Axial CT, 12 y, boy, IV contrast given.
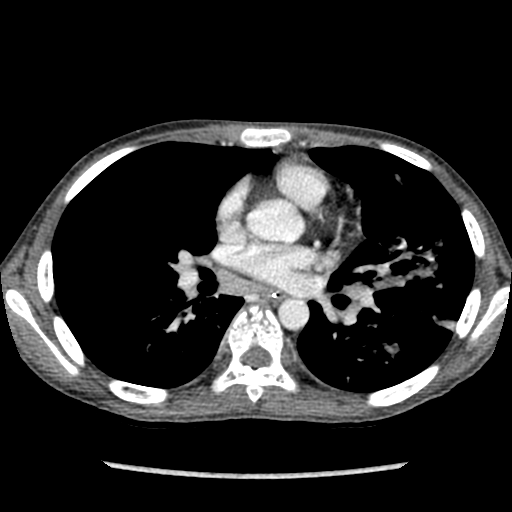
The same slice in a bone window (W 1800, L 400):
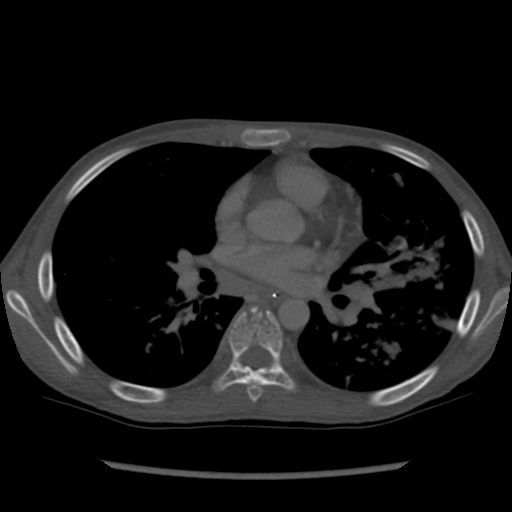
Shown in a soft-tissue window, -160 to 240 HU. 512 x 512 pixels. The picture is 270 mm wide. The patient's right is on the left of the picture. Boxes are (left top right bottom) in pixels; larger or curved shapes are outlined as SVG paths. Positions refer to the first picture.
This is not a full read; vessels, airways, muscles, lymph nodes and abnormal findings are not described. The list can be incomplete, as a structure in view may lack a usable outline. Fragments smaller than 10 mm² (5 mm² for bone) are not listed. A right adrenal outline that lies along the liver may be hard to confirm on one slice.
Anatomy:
Spinal canal: (244 347 267 366)
Right lung: outline M163 142L269 152L221 196L213 218L215 244L207 252L199 254L180 247L176 261L166 262L177 275L175 288L183 293L186 305L159 329L165 334L173 332L179 337L178 329L196 318L194 303L202 302L199 298L202 294L198 290L204 281L201 269L210 271L217 284L215 290L204 298L234 296L243 301L229 320L211 360L194 377L172 387L143 385L113 377L84 352L60 310L52 258L54 235L68 205L121 158Z
Left lung: outline M342 146L380 150L428 172L457 205L473 254V279L459 316L454 319L431 315L437 326L451 334L442 351L414 375L372 391L336 387L308 368L298 350V338L310 319L309 303L316 302L326 319L336 326H353L364 308L380 314L382 311L374 298L376 292L403 288L407 282L437 277L440 267L437 249L444 245V239L440 237L427 248L422 243L409 247L406 239L397 235L382 246L391 257L389 259L363 263L350 270L352 274L373 273L368 283L356 279L342 283L335 291L331 290V276L367 239L362 229L360 196L347 181L321 167L310 156L314 148Z with a hole M379 339L397 341L401 350L392 359L376 343Z; (332 294 349 308); (391 259 418 273)
Heart: outline M289 159L315 164L348 186L359 206L360 233L352 251L331 270L297 281H271L243 271L229 258L218 235L216 215L224 197L242 178L262 166Z
Esophagus: (263 287 284 301)
Bones: outline M9 290H15L22 296L28 305L31 315L39 329L56 347L60 354L75 367L77 370L76 373H70L59 361L43 338L32 325L25 318L16 313L8 305L5 296Z; (37 252 53 301); outline M56 317L63 321L77 342L82 353L83 362L81 364L76 362L67 353L60 343L54 329V319Z; outline M124 148L132 149L110 163L70 199L66 200V195L68 191L84 172L102 158Z; (110 381 165 403); outline M253 306L258 308L267 306L279 325L283 340L279 363L294 383L292 390L279 385H262L261 394L255 401L250 398L246 384L233 383L219 391L214 387L233 358L228 341L230 330L235 329L233 324L238 316L246 308Z with a hole M256 340L271 354L273 361L269 367L252 370L249 366H243L238 360L250 343Z; (242 128 289 145); outline M434 366L437 367L434 376L422 388L401 401L389 405H374L369 402L371 395L374 393L400 384Z; outline M384 144L395 145L417 154L428 162L429 167H421L386 150L383 147Z; outline M474 290H478L480 295V303L478 310L473 323L467 333L463 336H460L456 331V324L463 311L467 298Z; outline M465 210H467L473 216L479 226L483 237L484 249L482 255L480 256L474 251L468 231L464 223L463 212Z; outline M506 287L508 288V291L506 293V303L504 305L505 306L483 329L481 333L473 338L472 334L488 310L493 297L498 291Z
Skin surface: outline M194 119L314 122L366 128L415 142L442 159L481 200L510 247V302L484 364L436 399L392 417L360 423L250 419L194 423L137 421L72 399L42 380L20 354L1 301V258L52 189L90 151L142 128Z